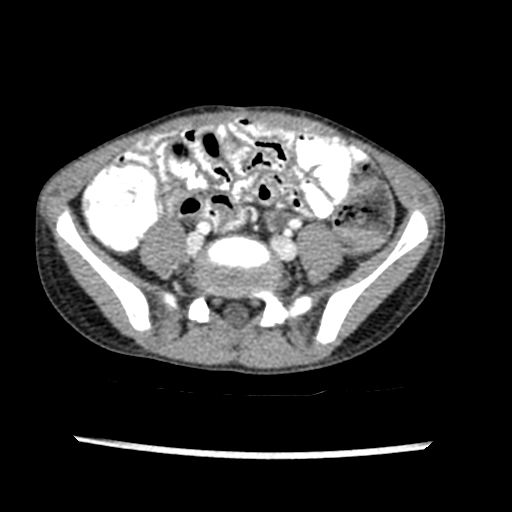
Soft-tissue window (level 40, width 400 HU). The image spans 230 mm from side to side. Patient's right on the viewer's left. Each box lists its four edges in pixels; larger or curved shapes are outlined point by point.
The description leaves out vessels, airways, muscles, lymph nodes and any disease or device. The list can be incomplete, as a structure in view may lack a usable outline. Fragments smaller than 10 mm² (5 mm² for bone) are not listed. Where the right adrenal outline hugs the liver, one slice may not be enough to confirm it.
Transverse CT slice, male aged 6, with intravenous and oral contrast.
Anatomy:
Large intestine: outline (121, 160) (134, 161) (147, 168) (157, 182) (160, 199) (157, 220) (146, 232) (141, 244) (131, 252) (110, 249) (95, 237) (86, 221) (81, 200) (95, 174) (104, 165); left=262, top=210, right=279, bottom=223; outline (368, 158) (379, 168) (391, 192) (394, 207) (393, 226) (388, 240) (380, 248) (370, 253) (355, 255) (347, 251) (337, 239) (332, 228) (332, 217) (350, 188) (350, 171) (356, 164). Small intestine at outline (238, 117) (331, 134) (349, 141) (368, 156) (350, 166) (345, 192) (326, 218) (317, 220) (296, 212) (249, 203) (244, 206) (247, 224) (221, 234) (212, 232) (208, 219) (178, 219) (167, 215) (156, 173) (135, 158) (116, 157) (131, 144) (165, 130). The bones are at outline (66, 211) (71, 218) (75, 230) (86, 246) (111, 270) (132, 283) (141, 292) (148, 308) (149, 327) (147, 329) (138, 330) (131, 324) (124, 307) (111, 287) (91, 264) (58, 233) (56, 229) (58, 218); left=166, top=296, right=175, bottom=306; left=188, top=298, right=209, bottom=322; outline (261, 291) (270, 292) (288, 312) (293, 307) (297, 299) (305, 296) (310, 299) (310, 305) (305, 311) (301, 313) (294, 316) (288, 315) (280, 323) (274, 323) (270, 326) (263, 326) (260, 322) (266, 307) (266, 301) (263, 298) (254, 295) (255, 293); outline (416, 210) (424, 217) (427, 226) (427, 234) (424, 239) (394, 260) (362, 291) (348, 310) (332, 341) (326, 343) (320, 342) (316, 338) (324, 310) (331, 296) (365, 279) (387, 259) (400, 240) (412, 214). The skin surface is at outline (201, 105) (283, 106) (318, 114) (382, 146) (412, 166) (431, 184) (444, 213) (441, 259) (422, 301) (387, 339) (361, 355) (332, 366) (292, 374) (248, 375) (194, 369) (111, 351) (87, 339) (59, 314) (44, 290) (36, 261) (36, 206) (46, 182) (73, 159) (120, 134) (168, 113).